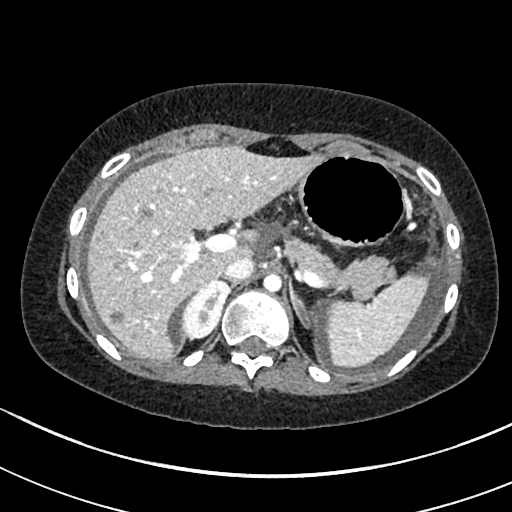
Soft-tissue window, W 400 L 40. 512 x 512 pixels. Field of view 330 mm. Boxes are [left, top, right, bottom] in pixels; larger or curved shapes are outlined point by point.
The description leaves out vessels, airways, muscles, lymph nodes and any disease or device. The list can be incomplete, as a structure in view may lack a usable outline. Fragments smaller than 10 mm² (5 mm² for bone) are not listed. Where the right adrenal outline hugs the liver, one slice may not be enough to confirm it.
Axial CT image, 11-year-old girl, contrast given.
On this slice:
The spinal canal is at [242, 336, 263, 357]. Liver: outline 218,146 241,148 270,157 319,155 322,159 291,188 254,213 195,231 197,240 209,250 219,253 234,247 238,243 237,233 244,229 255,230 259,240 251,257 231,261 220,277 195,289 174,309 167,323 167,334 172,343 172,352 168,356 140,355 108,329 94,304 88,277 88,252 94,227 114,191 133,172 190,150. The spleen is at outline 407,273 424,276 427,287 414,315 394,345 377,359 360,367 335,366 331,361 326,331 328,306 335,301 367,304 380,291. Stomach: outline 336,154 352,154 378,161 388,167 401,184 403,216 389,236 375,246 349,247 328,241 304,216 298,196 300,181 316,164. Pancreas at outline 289,236 295,236 314,244 320,253 327,256 341,270 355,261 362,262 373,255 382,256 394,265 396,279 391,283 383,283 367,299 358,301 353,298 349,288 329,287 313,271 304,270 297,266 292,268 289,259 284,254 284,240. Right adrenal gland at [225, 277, 235, 287]. Left adrenal gland at outline 289,279 291,280 292,290 295,297 304,305 306,314 299,306 299,304 297,302 295,303 297,310 308,327 308,329 302,324 298,318 291,302 289,291. The right kidney is at [182, 280, 229, 337]. Skeleton at [66, 268, 78, 297]; [70, 208, 86, 234]; outline 98,335 103,336 114,346 120,357 119,359 116,359 110,355 98,343; outline 122,154 128,154 128,160 112,174 102,177 102,170 107,162 112,158; [184, 351, 202, 366]; outline 251,291 264,293 273,298 283,309 288,321 288,330 287,336 278,345 268,345 265,340 255,334 249,335 234,344 227,342 222,330 226,310 238,296; outline 233,353 244,353 251,360 255,359 260,355 268,356 271,358 272,363 270,366 260,366 255,371 253,376 250,378 247,374 246,369 242,365 239,363 234,363 231,360; [309, 366, 329, 382]; outline 412,350 415,351 415,354 412,359 400,370 391,375 388,375 396,363; outline 419,168 426,170 436,179 440,188 439,194 435,194 432,192 422,181 417,172; [444, 285, 457, 311]; [446, 224, 459, 248]. The outer skin contour is at outline 221,82 298,84 377,98 421,118 456,150 469,169 487,212 499,282 493,339 485,357 467,378 418,405 359,423 314,429 234,429 187,423 133,409 71,381 38,355 22,320 22,267 36,216 65,163 94,130 131,104 175,88.